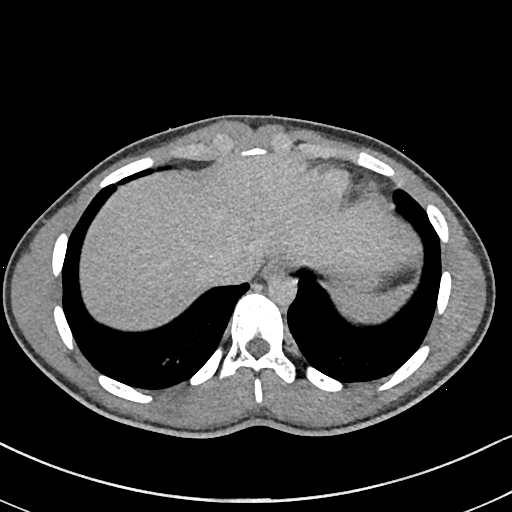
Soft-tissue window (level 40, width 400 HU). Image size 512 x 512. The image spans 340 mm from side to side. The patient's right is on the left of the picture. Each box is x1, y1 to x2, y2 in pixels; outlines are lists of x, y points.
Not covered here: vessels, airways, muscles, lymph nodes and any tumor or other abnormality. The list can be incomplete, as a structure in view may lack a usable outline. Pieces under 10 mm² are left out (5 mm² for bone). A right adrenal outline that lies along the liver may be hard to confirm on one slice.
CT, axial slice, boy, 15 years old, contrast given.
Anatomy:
| Structure | Location |
|---|---|
| Right lung | outline [110, 185, 114, 189, 87, 226, 77, 262, 79, 295, 94, 321, 118, 332, 149, 332, 169, 324, 209, 290, 220, 286, 231, 288, 231, 314, 217, 346, 190, 377, 167, 387, 136, 387, 98, 370, 78, 346, 64, 312, 62, 268, 68, 240, 92, 200]; 47.5 cm² |
| Liver | outline [274, 154, 299, 156, 323, 165, 313, 178, 311, 187, 315, 203, 324, 214, 336, 214, 363, 202, 384, 199, 417, 235, 421, 245, 419, 259, 400, 269, 335, 280, 307, 265, 247, 251, 234, 258, 182, 312, 159, 326, 141, 331, 125, 330, 92, 315, 84, 301, 80, 283, 82, 249, 96, 216, 115, 192, 140, 178, 160, 172, 192, 172, 226, 160]; 153.3 cm² |
| Spinal canal | x1=248 y1=338 x2=267 y2=356 |
| Esophagus | x1=261 y1=261 x2=285 y2=281; 1.7 cm² |
| Left lung | outline [398, 190, 409, 195, 422, 208, 439, 240, 440, 275, 433, 314, 418, 347, 396, 369, 374, 379, 341, 381, 323, 373, 306, 358, 288, 325, 288, 309, 296, 298, 298, 282, 304, 275, 312, 278, 325, 293, 336, 314, 359, 330, 379, 328, 409, 305, 422, 282, 426, 252, 417, 229, 394, 202, 394, 193]; 45.6 cm² |
| Heart | x1=314 y1=167 x2=382 y2=212; 9.2 cm² |
| Spleen | outline [409, 283, 414, 284, 415, 287, 402, 305, 386, 319, 371, 325, 360, 325, 345, 317, 335, 305, 327, 290, 328, 287, 333, 287, 353, 296, 375, 298]; 8.7 cm² |
| Stomach | outline [391, 272, 393, 272, 394, 275, 387, 286, 382, 291, 372, 296, 363, 296, 351, 293, 337, 286, 337, 284, 340, 282, 371, 276, 378, 276]; 3.7 cm² |
| Bones | x1=52 y1=234 x2=67 y2=275; outline [57, 306, 60, 307, 62, 310, 71, 333, 71, 348, 69, 348, 64, 343, 55, 323, 54, 309]; outline [100, 376, 105, 376, 129, 386, 137, 392, 149, 396, 151, 399, 143, 403, 115, 395, 102, 386, 99, 382]; outline [144, 158, 149, 158, 152, 161, 151, 165, 129, 175, 126, 175, 112, 183, 109, 183, 104, 186, 100, 185, 105, 177, 112, 172, 129, 163]; outline [217, 350, 219, 350, 221, 354, 217, 367, 213, 374, 205, 381, 199, 384, 193, 384, 191, 382, 192, 377]; outline [256, 293, 272, 302, 279, 311, 283, 333, 281, 350, 294, 368, 293, 380, 290, 382, 285, 381, 273, 368, 269, 367, 261, 367, 256, 370, 251, 366, 239, 366, 232, 374, 220, 377, 224, 360, 232, 346, 231, 325, 236, 306, 243, 297] with a hole [258, 330, 270, 344, 270, 350, 256, 360, 246, 351, 245, 344]; x1=242 y1=148 x2=265 y2=155; x1=254 y1=379 x2=262 y2=401; outline [308, 368, 313, 368, 337, 381, 341, 385, 341, 387, 337, 391, 323, 390, 310, 381, 308, 378]; outline [362, 152, 388, 165, 393, 170, 393, 173, 391, 175, 386, 175, 358, 163, 359, 155]; outline [424, 346, 428, 347, 427, 355, 421, 364, 412, 373, 391, 387, 387, 389, 380, 389, 381, 386, 389, 381, 393, 375, 419, 349]; outline [429, 205, 432, 205, 437, 208, 444, 217, 448, 227, 448, 239, 446, 241, 443, 241, 441, 239, 430, 221, 427, 213, 427, 208]; x1=437 y1=272 x2=451 y2=313 |
| Skin surface | outline [230, 114, 309, 120, 380, 140, 429, 174, 473, 226, 493, 272, 495, 300, 491, 319, 469, 358, 417, 403, 372, 425, 335, 435, 298, 435, 256, 425, 215, 437, 179, 437, 127, 425, 95, 412, 49, 378, 17, 342, 1, 310, 1, 278, 20, 239, 42, 213, 87, 172, 123, 147, 170, 128] |